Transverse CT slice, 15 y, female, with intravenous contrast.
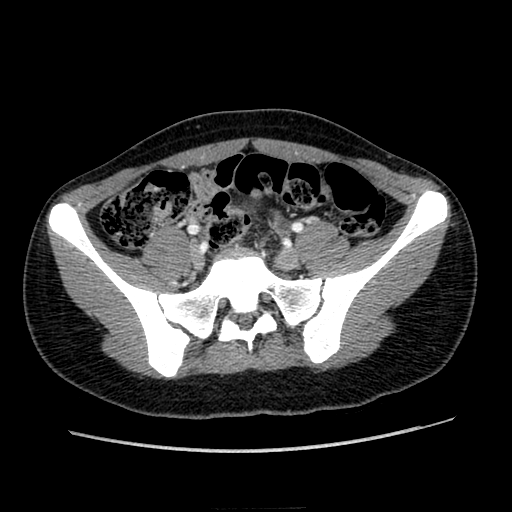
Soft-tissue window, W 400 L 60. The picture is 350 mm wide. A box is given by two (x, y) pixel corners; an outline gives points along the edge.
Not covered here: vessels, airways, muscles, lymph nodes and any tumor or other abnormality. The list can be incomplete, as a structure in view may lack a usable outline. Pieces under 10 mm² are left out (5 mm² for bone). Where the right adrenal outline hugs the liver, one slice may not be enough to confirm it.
Outlined structures:
- Small intestine: outline (236, 152) (241, 152) (242, 156) (235, 166) (230, 186) (227, 188) (216, 190) (206, 199) (199, 199) (195, 194) (194, 185) (190, 174) (199, 173) (204, 170) (210, 170) (218, 161); 5.9 cm²
- Large intestine: outline (159, 168) (185, 172) (191, 183) (192, 198) (198, 200) (201, 207) (216, 192) (227, 191) (233, 206) (252, 218) (245, 236) (219, 249) (212, 249) (207, 240) (207, 223) (198, 210) (157, 228) (140, 248) (119, 244) (100, 224) (102, 205) (149, 171); outline (250, 152) (309, 162) (318, 167) (333, 161) (354, 167) (384, 196) (386, 214) (383, 223) (371, 235) (350, 236) (344, 234) (339, 226) (345, 214) (329, 200) (312, 208) (299, 209) (287, 205) (270, 192) (259, 196) (241, 192) (235, 187) (233, 176) (241, 159); 66.2 cm²
- Urinary bladder: (242, 197)-(259, 211)
- Bones: outline (426, 191) (438, 192) (445, 198) (447, 214) (444, 220) (406, 244) (364, 284) (347, 309) (338, 349) (325, 360) (316, 363) (310, 359) (304, 350) (303, 335) (304, 326) (320, 311) (323, 298) (320, 297) (315, 311) (308, 318) (291, 325) (272, 295) (261, 291) (252, 311) (237, 312) (227, 297) (221, 297) (211, 332) (204, 338) (168, 319) (166, 321) (173, 328) (181, 330) (189, 338) (181, 364) (172, 376) (165, 376) (150, 365) (141, 322) (125, 295) (92, 259) (56, 233) (49, 224) (52, 208) (60, 203) (68, 204) (76, 211) (88, 239) (102, 260) (130, 285) (156, 295) (194, 290) (207, 277) (214, 263) (221, 259) (257, 256) (279, 278) (321, 278) (321, 296) (327, 277) (362, 270) (386, 252) (400, 236) (419, 198); outline (265, 313) (268, 313) (272, 317) (276, 323) (276, 327) (274, 330) (267, 331) (265, 333) (258, 332) (251, 341) (251, 349) (249, 349) (248, 342) (244, 339) (236, 338) (223, 341) (218, 338) (221, 333) (222, 323) (225, 319) (233, 322) (237, 325) (240, 330) (247, 331) (250, 330) (257, 320)
- Skin surface: outline (261, 108) (298, 110) (330, 120) (424, 168) (452, 191) (473, 234) (477, 285) (467, 329) (451, 358) (433, 377) (407, 391) (351, 409) (305, 415) (194, 420) (153, 417) (122, 409) (65, 382) (36, 350) (26, 324) (22, 299) (26, 251) (45, 203) (70, 180) (176, 122) (211, 112)